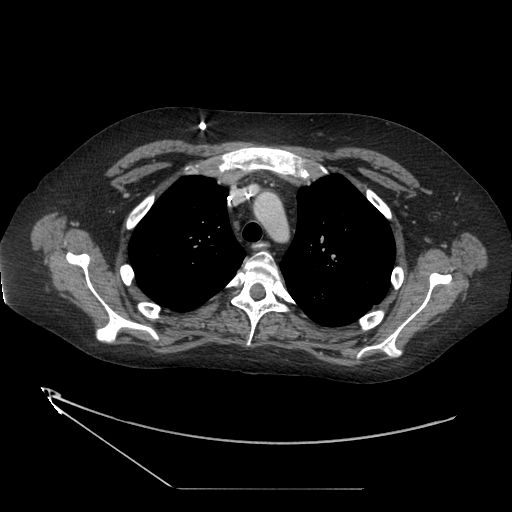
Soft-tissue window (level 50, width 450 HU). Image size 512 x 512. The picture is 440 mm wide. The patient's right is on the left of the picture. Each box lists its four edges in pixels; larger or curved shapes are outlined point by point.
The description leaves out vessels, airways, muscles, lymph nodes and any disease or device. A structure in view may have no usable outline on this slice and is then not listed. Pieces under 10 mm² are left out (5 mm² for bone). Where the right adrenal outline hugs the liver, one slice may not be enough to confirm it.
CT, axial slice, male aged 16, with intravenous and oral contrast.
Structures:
The right lung is at outline (184, 176) (211, 178) (226, 189) (225, 208) (229, 226) (245, 255) (235, 274) (217, 292) (193, 309) (177, 311) (157, 303) (140, 288) (128, 246) (140, 221) (158, 199). Spinal canal at left=249, top=283, right=265, bottom=301. The esophagus is at left=251, top=243, right=268, bottom=250. Left lung at outline (332, 174) (339, 174) (347, 180) (387, 221) (395, 243) (395, 258) (383, 298) (344, 325) (323, 325) (309, 317) (290, 294) (280, 268) (296, 233) (298, 191) with a hole (321, 235) (324, 236) (322, 244) (318, 239) with a hole (331, 253) (336, 255) (336, 262) (329, 257). Bones at outline (68, 252) (71, 252) (75, 255) (86, 253) (90, 257) (90, 261) (87, 267) (88, 277) (96, 293) (118, 315) (132, 322) (150, 327) (156, 333) (158, 338) (155, 339) (145, 330) (121, 327) (116, 332) (115, 338) (112, 341) (98, 339) (96, 335) (97, 331) (109, 322) (109, 315) (102, 303) (87, 286) (85, 274) (82, 267) (69, 263) (65, 258); left=119, top=264, right=133, bottom=285; outline (150, 196) (153, 196) (154, 198) (150, 207) (132, 227) (128, 228) (126, 226) (126, 222) (133, 210); left=138, top=302, right=159, bottom=319; left=183, top=165, right=199, bottom=174; left=220, top=147, right=309, bottom=178; left=226, top=177, right=234, bottom=183; outline (263, 249) (267, 249) (275, 254) (281, 276) (281, 284) (293, 302) (286, 302) (277, 294) (274, 294) (275, 300) (277, 302) (281, 301) (287, 309) (279, 312) (271, 310) (264, 313) (255, 324) (248, 344) (251, 330) (249, 316) (243, 309) (231, 302) (240, 293) (243, 286) (240, 284) (227, 286) (239, 272) (244, 273) (246, 271) (244, 268) (245, 263) with a hole (258, 281) (264, 286) (266, 296) (261, 300) (254, 301) (249, 295) (249, 288); outline (434, 272) (442, 275) (449, 274) (452, 277) (452, 279) (449, 284) (437, 284) (432, 289) (430, 298) (425, 307) (418, 312) (401, 329) (394, 342) (396, 348) (401, 352) (400, 354) (389, 355) (383, 350) (377, 348) (367, 350) (358, 357) (358, 352) (365, 347) (374, 346) (381, 343) (389, 335) (393, 333) (423, 303) (429, 289) (429, 275); left=360, top=310, right=383, bottom=330; outline (368, 190) (373, 192) (388, 207) (391, 213) (391, 217) (385, 216) (367, 198) (366, 192); left=391, top=267, right=404, bottom=289. Skin surface at outline (170, 106) (244, 112) (364, 114) (395, 122) (425, 136) (485, 189) (503, 216) (511, 240) (510, 290) (505, 306) (426, 366) (405, 377) (380, 383) (347, 383) (306, 375) (255, 374) (205, 367) (127, 367) (93, 357) (11, 309) (1, 294) (0, 240) (22, 199) (47, 173) (99, 131) (133, 114).